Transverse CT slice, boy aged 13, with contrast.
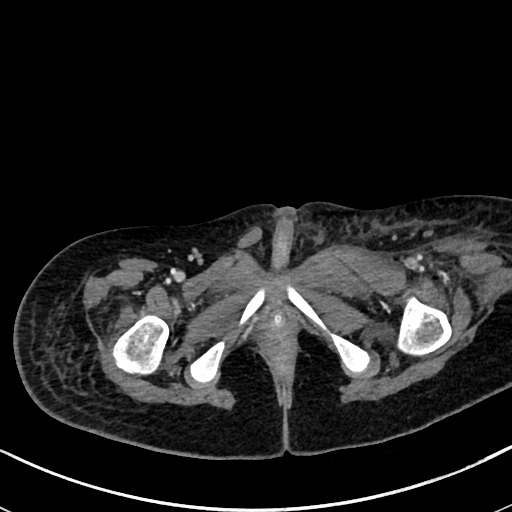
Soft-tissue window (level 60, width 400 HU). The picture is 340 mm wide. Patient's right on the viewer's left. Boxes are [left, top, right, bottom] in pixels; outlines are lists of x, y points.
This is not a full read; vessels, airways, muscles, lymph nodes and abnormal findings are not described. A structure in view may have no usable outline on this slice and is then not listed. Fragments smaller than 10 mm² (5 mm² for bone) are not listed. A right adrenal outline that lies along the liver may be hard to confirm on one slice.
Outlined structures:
- Upper right femur: [112, 316, 168, 374]
- Gonad: [246, 227, 261, 243]
- Prostate gland: [269, 309, 286, 327]
- Upper left femur: [398, 297, 450, 354]
- Remaining bones: outline 220,342 223,344 223,349 213,377 207,381 199,381 195,379 192,376 190,370 192,364 213,346; outline 260,291 263,292 263,300 253,313 244,321 242,321 242,315 247,305; outline 290,288 293,289 307,303 319,318 322,324 319,324 313,320 290,299 288,295 288,290; outline 333,335 339,336 366,353 369,359 366,366 363,369 360,371 353,371 345,364 334,343 332,338
- Body surface (skin): outline 454,194 511,199 511,388 421,431 377,445 309,457 286,455 264,461 190,459 118,443 65,425 43,411 22,382 13,345 14,323 20,302 44,266 61,250 86,236 131,226 194,224 256,204 298,206 329,202 353,208 384,208